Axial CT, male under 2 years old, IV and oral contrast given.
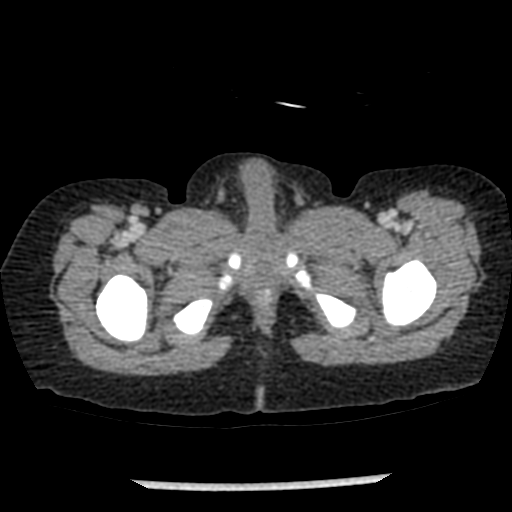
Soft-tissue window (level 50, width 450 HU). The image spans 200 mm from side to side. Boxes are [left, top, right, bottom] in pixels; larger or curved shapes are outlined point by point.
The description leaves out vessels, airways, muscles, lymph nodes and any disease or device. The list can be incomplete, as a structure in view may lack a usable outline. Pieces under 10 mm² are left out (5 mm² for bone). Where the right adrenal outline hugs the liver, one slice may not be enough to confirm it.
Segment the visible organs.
- Right proximal femur: outline 116,274 125,274 130,277 145,290 147,295 145,330 143,336 137,341 127,342 115,337 101,324 96,313 98,296
- Rectum: [253, 288, 276, 317]
- Left proximal femur: outline 411,260 420,261 434,277 437,285 435,295 429,307 420,316 403,325 392,325 384,318 382,313 384,275 386,272 395,271
- Other bones: [174, 299, 212, 334]; [219, 275, 231, 289]; [228, 254, 240, 269]; [286, 253, 297, 267]; [295, 270, 310, 288]; [316, 294, 355, 327]
- Skin surface: outline 232,152 264,154 318,170 327,177 338,196 348,195 364,175 377,170 441,164 468,168 489,179 501,191 505,203 511,241 511,270 499,332 478,380 461,389 380,404 273,413 224,411 209,415 105,407 39,387 26,367 12,332 1,272 18,231 35,206 62,186 102,178 149,180 162,186 169,199 178,203 185,197 191,176 202,164 215,156